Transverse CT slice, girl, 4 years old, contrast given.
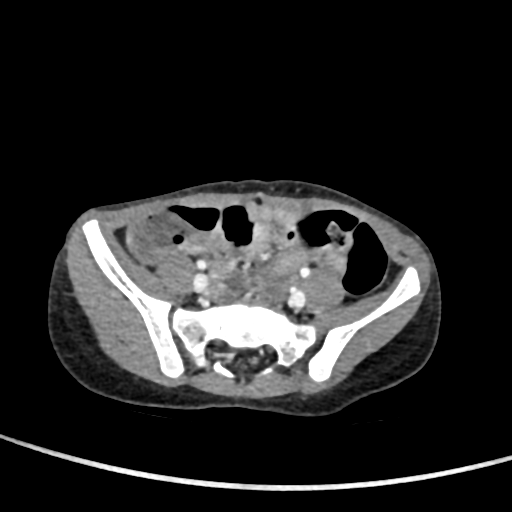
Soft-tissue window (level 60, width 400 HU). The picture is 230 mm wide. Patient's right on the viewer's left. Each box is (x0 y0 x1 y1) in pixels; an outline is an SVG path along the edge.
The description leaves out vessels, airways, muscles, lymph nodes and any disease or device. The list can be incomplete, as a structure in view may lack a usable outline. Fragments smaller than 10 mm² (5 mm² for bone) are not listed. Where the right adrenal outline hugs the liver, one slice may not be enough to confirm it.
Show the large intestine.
Outline M178 204L220 208L219 226L213 243L196 255L174 251L152 265L143 263L126 246L125 234L128 225L147 212Z; (208 281 229 301); outline M320 208H340L352 212L378 233L388 251L390 265L385 280L377 289L360 297L347 295L341 286L344 256L338 251L313 253L302 244L295 222L311 210Z.
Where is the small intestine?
Outline M247 201L298 205L300 215L292 221L298 241L310 255H340L341 270L328 265L303 266L298 272L299 280L290 286L282 301L249 292L233 296L226 280L209 278L203 256L218 238L223 207Z.
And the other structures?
- Skeleton: outline M94 219L97 221L99 230L111 253L128 278L145 294L170 304L167 315L168 327L183 366V371L177 377H170L162 371L141 314L130 299L102 271L95 260L82 228L86 222Z; outline M233 304L260 306L281 314L296 326H312L315 339L301 356L285 365L278 363V352L268 343L254 347H236L224 339L211 338L203 347L202 356L205 362L199 365L173 327L174 313L179 308L197 312Z; (214 362 232 377); outline M409 267H412L417 273L419 291L399 305L358 328L339 353L329 376L322 381L314 380L309 374V363L322 348L328 332L335 327L344 326L360 320L378 308L392 294Z
- Outer skin contour: outline M248 179L296 180L330 188L401 222L424 242L437 269L441 294L439 331L425 363L395 386L341 411L315 418L238 408L170 410L145 407L110 399L79 383L58 359L47 323L48 291L54 261L73 222L84 212L102 205L168 194L207 183Z